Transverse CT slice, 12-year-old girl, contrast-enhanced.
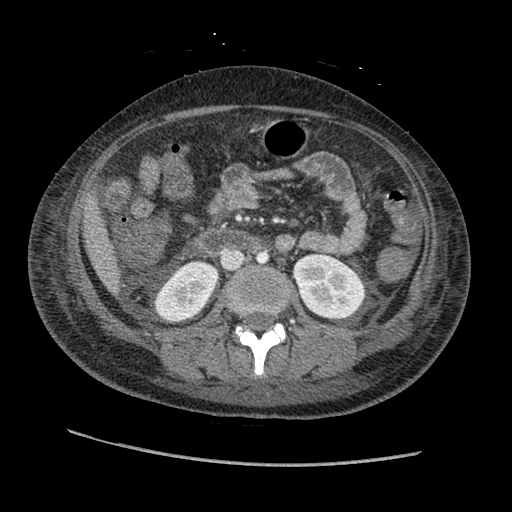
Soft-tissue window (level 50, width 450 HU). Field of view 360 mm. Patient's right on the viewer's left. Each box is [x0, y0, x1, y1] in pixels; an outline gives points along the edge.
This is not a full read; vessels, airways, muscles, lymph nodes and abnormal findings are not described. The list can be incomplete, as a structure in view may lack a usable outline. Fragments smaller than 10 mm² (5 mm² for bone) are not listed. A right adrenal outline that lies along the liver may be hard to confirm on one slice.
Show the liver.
Outline 93,191 117,260 119,270 119,290 117,293 111,292 103,283 88,257 83,242 82,217 84,204 88,194.
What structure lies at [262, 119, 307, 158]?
Stomach.
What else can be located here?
- Small bowel: [105, 156, 158, 218]; [181, 213, 197, 224]; outline 313,152 330,152 339,156 351,172 367,219 363,239 351,253 339,255 313,249 281,251 276,247 275,239 285,232 298,235 312,231 336,236 344,226 344,214 327,196 323,185 306,175 258,182 255,185 257,207 226,211 219,216 208,213 208,206 220,189 220,175 231,163 242,162 252,172 261,172 287,166
- Large bowel: [113, 212, 169, 269]; [158, 141, 195, 201]; [374, 246, 414, 285]; [378, 186, 421, 240]
- Right kidney: outline 198,260 209,262 217,270 217,278 210,297 201,310 188,319 182,321 164,319 159,315 155,307 159,292 179,268 188,262
- Duodenum: [193, 228, 268, 258]
- Left kidney: outline 313,253 331,256 351,268 359,276 364,287 364,295 359,305 347,316 331,318 319,315 303,301 292,273 292,267 302,257
- Bone: outline 277,324 282,325 284,330 284,337 281,338 276,344 270,347 266,352 263,361 263,371 261,374 257,374 254,371 255,365 253,352 248,345 245,345 240,341 236,328 239,326 239,330 241,332 251,332 259,341 266,332 272,330
- Body surface (skin): outline 242,65 272,66 301,72 330,82 368,102 406,131 432,158 448,181 461,209 469,242 471,273 465,306 453,334 437,358 414,382 392,397 359,411 323,419 215,417 132,397 104,385 78,366 50,335 36,309 28,277 30,229 46,188 71,154 106,121 152,90 201,70